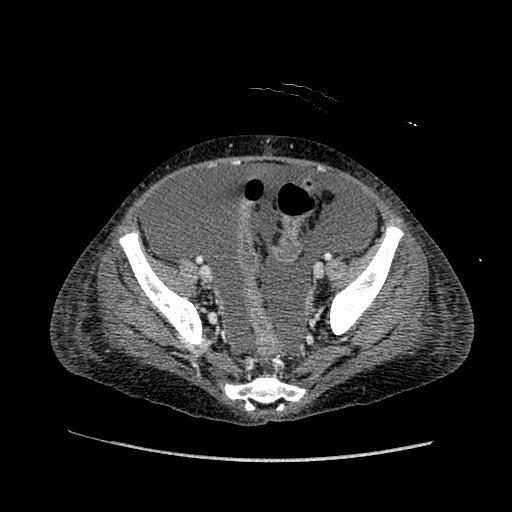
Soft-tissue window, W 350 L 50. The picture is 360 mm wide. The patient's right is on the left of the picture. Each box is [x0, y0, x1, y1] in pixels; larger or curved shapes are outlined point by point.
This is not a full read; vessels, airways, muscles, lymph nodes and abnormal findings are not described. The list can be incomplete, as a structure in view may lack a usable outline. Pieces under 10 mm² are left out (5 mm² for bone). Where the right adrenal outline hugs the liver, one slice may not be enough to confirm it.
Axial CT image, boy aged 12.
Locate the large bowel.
Outline 251,179 257,179 261,182 263,186 263,195 255,204 248,205 242,201 241,191 244,183; outline 306,178 311,179 314,183 312,191 317,204 297,232 302,249 296,259 289,263 272,261 268,256 268,247 278,242 283,230 283,225 276,208 276,192 279,186 285,182 289,181 301,185; area 14.6 cm².
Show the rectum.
Outline 241,203 250,207 251,238 257,255 257,284 279,348 278,354 271,360 261,356 258,352 245,302 238,253 238,224; area 13.2 cm².
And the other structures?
Bone: outline 131,233 137,235 140,249 159,280 176,295 190,302 196,309 201,323 200,342 193,344 185,341 185,338 142,289 120,243 122,237; outline 272,377 281,383 302,389 304,390 304,393 296,401 291,401 281,396 267,402 260,401 252,397 248,397 246,399 233,399 226,394 225,387 227,384 233,386 245,385 258,378; [246, 402, 253, 409]; outline 389,227 399,229 402,235 398,240 382,286 369,305 344,332 340,334 334,333 329,321 331,304 334,298 369,265
Body surface (skin): outline 232,135 282,135 319,142 365,167 400,198 446,257 471,306 471,347 456,369 434,381 375,403 292,421 235,425 193,417 132,397 76,375 59,361 50,340 52,310 66,277 84,249 130,192 155,168 191,146